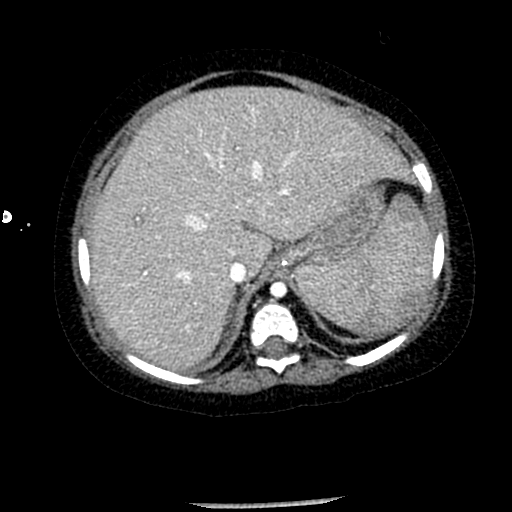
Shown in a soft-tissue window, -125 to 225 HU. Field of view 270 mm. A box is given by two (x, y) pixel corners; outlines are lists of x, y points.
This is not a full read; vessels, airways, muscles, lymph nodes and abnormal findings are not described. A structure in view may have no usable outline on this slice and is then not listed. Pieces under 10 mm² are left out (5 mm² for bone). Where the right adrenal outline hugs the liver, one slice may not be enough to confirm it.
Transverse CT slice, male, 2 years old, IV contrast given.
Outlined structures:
- Liver: outline (230, 87) (293, 90) (348, 110) (393, 151) (415, 181) (381, 175) (359, 183) (317, 224) (294, 239) (273, 235) (253, 221) (240, 217) (237, 221) (239, 228) (244, 233) (267, 238) (271, 248) (251, 277) (242, 260) (232, 259) (229, 262) (226, 276) (233, 289) (212, 352) (189, 369) (173, 371) (122, 343) (100, 315) (92, 293) (90, 225) (98, 200) (132, 138) (153, 114) (188, 94)
- Spinal canal: (264, 336)-(287, 357)
- Esophagus: (280, 252)-(298, 266)
- Stomach: outline (377, 178) (384, 180) (386, 184) (383, 194) (385, 213) (369, 237) (342, 262) (325, 265) (299, 261) (299, 254) (290, 248) (292, 243) (317, 226) (358, 186)
- Spleen: outline (399, 193) (414, 202) (429, 232) (430, 267) (425, 295) (415, 313) (402, 325) (382, 333) (358, 333) (332, 320) (313, 305) (300, 290) (296, 274) (305, 266) (334, 267) (351, 257) (371, 237) (392, 199)
- Bones: (79, 239)-(89, 283); outline (129, 356) (133, 356) (146, 363) (172, 372) (179, 376) (199, 381) (196, 383) (179, 383) (155, 376) (135, 365) (129, 359); (252, 304)-(297, 345); (257, 355)-(298, 372); outline (399, 336) (404, 336) (404, 339) (396, 347) (369, 363) (363, 365) (356, 365) (347, 361) (350, 358) (364, 355); (413, 164)-(431, 191); (433, 234)-(443, 277)
- Skin surface: outline (231, 48) (290, 50) (325, 60) (398, 98) (418, 116) (433, 136) (459, 189) (471, 229) (475, 258) (475, 289) (469, 323) (455, 349) (434, 369) (408, 381) (336, 403) (262, 414) (208, 416) (151, 405) (117, 393) (97, 380) (72, 350) (62, 329) (54, 297) (53, 243) (60, 196) (82, 139) (109, 103) (143, 74) (181, 56)